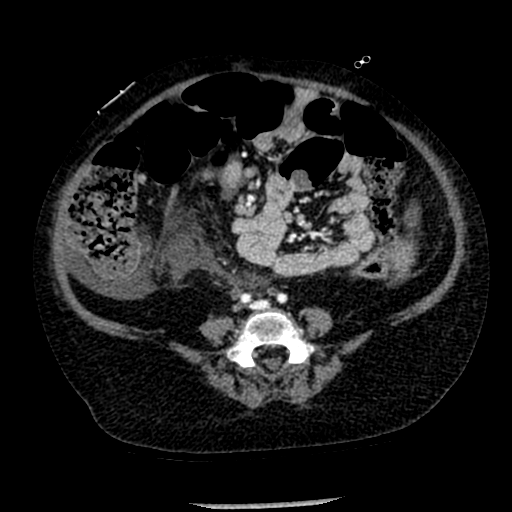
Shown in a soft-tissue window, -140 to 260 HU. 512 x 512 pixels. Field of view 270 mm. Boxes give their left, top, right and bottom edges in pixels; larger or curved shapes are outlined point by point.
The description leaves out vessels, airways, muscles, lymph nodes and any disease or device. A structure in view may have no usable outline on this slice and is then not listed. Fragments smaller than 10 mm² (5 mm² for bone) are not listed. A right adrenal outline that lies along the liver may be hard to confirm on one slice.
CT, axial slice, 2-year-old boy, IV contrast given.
Structures:
[{"structure": "spleen", "location": ["outline (412, 199) (415, 199) (420, 205) (419, 243) (415, 261) (412, 267) (406, 271) (384, 260) (382, 258) (382, 254) (389, 247) (394, 245) (404, 233) (403, 215) (408, 203)"]},
{"structure": "small bowel", "location": ["outline (224, 71) (250, 72) (266, 79) (286, 81) (335, 99) (335, 115) (342, 126) (342, 150) (348, 156) (364, 161) (360, 177) (371, 200) (367, 208) (375, 242) (369, 251) (360, 253) (357, 262) (311, 274) (283, 276) (237, 253) (235, 244) (239, 234) (230, 230) (230, 222) (235, 217) (253, 218) (262, 210) (266, 201) (265, 179) (276, 164) (262, 157) (249, 142) (237, 135) (231, 118) (194, 107) (180, 98) (180, 91) (185, 85) with a hole (349, 172) (351, 176) (346, 183) (350, 192) (333, 200) (326, 210) (343, 217) (342, 229) (346, 239) (313, 252) (277, 255) (275, 250) (287, 229) (282, 213) (293, 193) (316, 189) (331, 175)", "outline (220, 147) (236, 151) (241, 156) (244, 165) (241, 188) (229, 202) (225, 202) (221, 199) (220, 182) (217, 177) (200, 182) (192, 176) (198, 168) (204, 167) (207, 164) (208, 156)"]},
{"structure": "large bowel", "location": ["outline (162, 99) (228, 119) (232, 127) (231, 143) (228, 146) (221, 144) (203, 157) (195, 157) (175, 185) (158, 184) (143, 169) (137, 172) (135, 212) (151, 236) (151, 248) (129, 277) (103, 278) (78, 248) (63, 240) (61, 229) (66, 204) (76, 180) (97, 150)", "outline (345, 100) (377, 111) (408, 150) (407, 165) (394, 198) (400, 235) (380, 256) (390, 267) (386, 278) (366, 278) (352, 271) (373, 251) (378, 238) (371, 224) (370, 206) (373, 200) (362, 176) (366, 162) (360, 156) (347, 153) (343, 144) (344, 126) (338, 111)"]},
{"structure": "bone", "location": ["outline (266, 312) (283, 314) (296, 331) (297, 337) (306, 345) (313, 348) (308, 352) (303, 361) (290, 363) (288, 361) (290, 355) (288, 348) (279, 343) (256, 345) (251, 352) (254, 363) (252, 366) (243, 367) (236, 361) (227, 358) (226, 349) (232, 345) (234, 347) (237, 345) (244, 332) (245, 324) (255, 315)"]},
{"structure": "body surface (skin)", "location": ["outline (231, 55) (318, 60) (362, 74) (402, 102) (434, 132) (456, 159) (473, 188) (483, 215) (489, 251) (489, 287) (481, 330) (471, 356) (454, 384) (425, 416) (404, 429) (356, 442) (279, 451) (222, 455) (156, 451) (123, 443) (103, 431) (54, 357) (36, 303) (32, 250) (40, 208) (60, 164) (99, 110) (127, 85) (174, 62) (202, 56)"]}]